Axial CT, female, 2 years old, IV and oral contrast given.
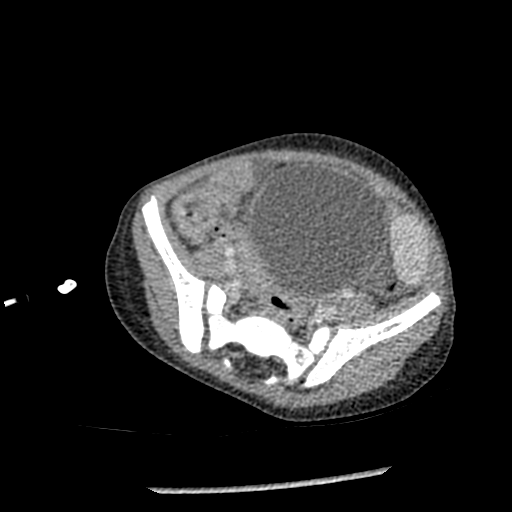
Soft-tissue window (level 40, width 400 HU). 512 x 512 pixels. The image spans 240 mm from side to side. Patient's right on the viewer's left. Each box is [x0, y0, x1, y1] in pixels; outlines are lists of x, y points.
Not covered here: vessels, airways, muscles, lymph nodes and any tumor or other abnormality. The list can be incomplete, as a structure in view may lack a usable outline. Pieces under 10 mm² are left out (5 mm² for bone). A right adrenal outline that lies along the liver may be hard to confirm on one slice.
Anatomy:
| Label | Position |
|---|---|
| Urinary bladder | outline 299,164 328,166 360,179 375,193 383,210 383,235 366,266 349,282 326,291 298,291 279,281 260,259 250,236 252,207 265,181 275,172; 29.9 cm² |
| Rectum | [254, 290, 303, 327]; 2.9 cm² |
| Bones | outline 152,196 155,197 157,202 160,222 173,252 185,270 204,283 200,308 203,332 200,349 197,352 187,349 182,341 175,286 169,270 147,229 142,208; outline 213,284 225,294 220,314 228,322 234,324 253,316 266,318 282,327 292,342 307,350 310,349 309,344 314,333 320,328 327,327 329,337 323,349 314,353 313,360 297,377 291,379 288,376 287,364 278,355 265,356 253,353 237,341 228,341 212,349 209,346 211,336 209,318 213,315 208,311 206,302 208,291; [268, 377, 275, 383]; outline 431,292 439,298 440,303 410,326 388,338 370,344 358,354 352,356 325,381 315,385 305,385 309,373 326,352 340,327 349,327 355,330 389,320 413,307 |
| Skin surface | outline 298,132 328,134 361,144 391,161 411,180 429,206 443,236 455,300 454,330 448,355 438,372 422,388 382,409 310,422 289,421 264,413 155,357 129,334 118,319 105,281 106,256 114,230 125,205 142,187 219,152 263,138 |